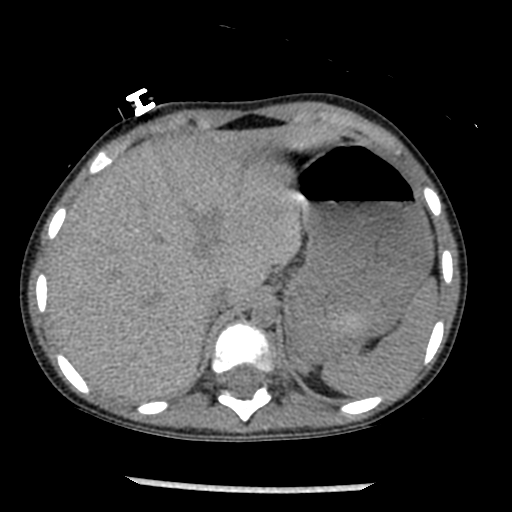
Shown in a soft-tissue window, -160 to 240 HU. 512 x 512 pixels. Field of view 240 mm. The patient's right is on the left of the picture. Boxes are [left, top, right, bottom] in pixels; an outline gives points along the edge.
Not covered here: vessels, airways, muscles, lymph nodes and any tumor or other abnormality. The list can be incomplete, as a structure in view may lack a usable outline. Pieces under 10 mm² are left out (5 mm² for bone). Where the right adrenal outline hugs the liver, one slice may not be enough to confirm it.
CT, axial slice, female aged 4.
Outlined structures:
The liver is at outline 303,119 323,121 341,136 307,154 287,153 293,166 292,183 299,205 300,233 296,252 259,287 225,305 216,314 205,334 197,374 183,393 146,402 123,402 97,391 63,352 48,311 48,254 81,188 125,152 162,134 198,129 259,130; 111.8 cm². The spinal canal is at [225, 366, 261, 396]. Pancreas at outline 287,293 314,321 317,329 333,354 331,357 310,365 294,350 290,341 284,316 284,304; 4.0 cm². The left adrenal gland is at outline 284,328 292,351 311,370 311,373 306,377 299,373 290,358 286,347. The stomach is at outline 343,143 358,143 371,148 404,174 421,201 434,245 431,269 414,289 396,326 358,353 346,357 334,352 314,317 297,301 288,285 290,277 305,262 307,253 304,213 295,183 309,160; 47.8 cm². Large intestine at [290, 154, 306, 167]. Spleen: outline 430,277 434,279 436,294 433,327 415,370 402,385 381,394 353,396 321,378 320,368 326,362 372,353 379,341 398,328 413,296; 12.6 cm². The bones are at [36, 275, 46, 311]; [48, 209, 65, 237]; [58, 356, 87, 392]; [90, 152, 111, 172]; [139, 401, 166, 414]; [213, 324, 272, 372]; outline 262,388 265,389 265,391 270,397 269,400 257,408 245,420 242,419 233,409 223,404 218,399 221,395 228,394 237,400 251,400 254,397 254,394 259,389; [342, 397, 380, 414]; [424, 188, 440, 215]; [425, 322, 443, 362]; [442, 251, 452, 282]. Skin surface at outline 302,92 323,92 350,98 384,116 419,151 451,203 465,246 467,291 453,346 437,374 410,401 376,423 356,431 309,439 176,439 129,429 73,405 50,382 38,364 20,311 20,272 26,247 56,189 109,128 126,118 142,115 163,102 251,101.